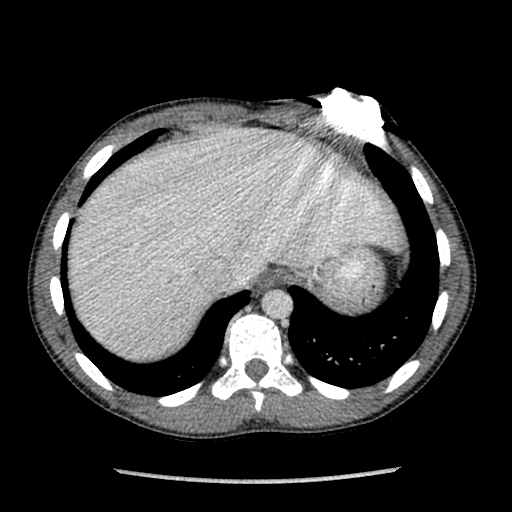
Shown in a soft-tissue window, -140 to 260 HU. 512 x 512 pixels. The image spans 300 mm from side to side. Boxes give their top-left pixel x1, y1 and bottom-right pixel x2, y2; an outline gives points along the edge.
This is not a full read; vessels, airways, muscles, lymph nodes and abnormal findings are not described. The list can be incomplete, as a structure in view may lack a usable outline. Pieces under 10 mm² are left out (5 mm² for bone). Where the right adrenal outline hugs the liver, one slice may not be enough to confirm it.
Transverse CT slice, 12-year-old male, with intravenous and oral contrast.
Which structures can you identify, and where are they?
- Spinal canal: x1=245 y1=359 x2=268 y2=378
- Right lung: outline [242, 292, 247, 293, 249, 300, 228, 319, 219, 351, 206, 373, 187, 387, 161, 395, 132, 391, 112, 380, 82, 349, 69, 316, 71, 313, 81, 329, 111, 356, 134, 366, 149, 366, 179, 354, 192, 341, 205, 316, 217, 302]; outline [154, 131, 157, 131, 158, 133, 150, 143, 140, 151, 130, 155, 123, 160, 105, 175, 88, 193, 85, 192, 86, 187, 92, 177, 116, 153, 139, 138]
- Left lung: outline [369, 144, 385, 153, 407, 173, 421, 199, 437, 248, 437, 293, 425, 334, 411, 354, 392, 372, 373, 383, 343, 387, 313, 375, 296, 355, 289, 337, 294, 311, 291, 289, 300, 288, 336, 316, 357, 319, 382, 308, 402, 287, 412, 263, 412, 243, 398, 205, 368, 162, 365, 147] with a hole [326, 351, 342, 365, 340, 368, 325, 361]
- Esophagus: x1=261 y1=267 x2=282 y2=287
- Liver: outline [229, 127, 263, 128, 299, 135, 336, 168, 369, 182, 397, 224, 401, 236, 398, 249, 393, 252, 376, 244, 357, 242, 313, 267, 268, 262, 254, 279, 209, 302, 191, 336, 180, 348, 146, 363, 126, 360, 89, 333, 74, 307, 69, 254, 76, 220, 104, 182, 126, 164, 181, 136]
- Stomach: outline [355, 246, 365, 246, 377, 254, 386, 272, 381, 299, 364, 312, 341, 313, 329, 306, 306, 284, 288, 276, 289, 270, 318, 268]
- Bones: x1=50 y1=278 x2=63 y2=312; x1=53 y1=214 x2=67 y2=246; outline [78, 354, 81, 354, 87, 358, 98, 369, 109, 384, 110, 387, 108, 389, 93, 380, 84, 371, 76, 359, 76, 356]; outline [107, 146, 111, 147, 111, 152, 108, 158, 96, 171, 86, 176, 84, 174, 84, 169, 88, 162, 95, 154]; outline [193, 386, 196, 386, 197, 388, 194, 394, 185, 402, 173, 406, 165, 405, 162, 403, 162, 398]; outline [250, 314, 270, 320, 277, 329, 281, 345, 280, 362, 289, 377, 301, 387, 298, 393, 288, 395, 277, 387, 261, 385, 260, 381, 268, 372, 269, 367, 259, 357, 254, 357, 244, 364, 244, 371, 253, 382, 251, 387, 240, 388, 224, 399, 212, 392, 214, 384, 232, 365, 229, 345, 230, 329, 236, 320]; x1=254 y1=392 x2=263 y2=408; outline [314, 379, 342, 388, 346, 391, 347, 394, 341, 399, 333, 399, 327, 397, 314, 385, 312, 381]; outline [409, 362, 417, 363, 418, 366, 415, 371, 401, 384, 391, 390, 388, 390, 390, 381, 395, 373, 402, 366]; outline [414, 169, 417, 170, 425, 179, 431, 192, 431, 201, 427, 201, 424, 199, 418, 191, 412, 176, 412, 171]; x1=432 y1=293 x2=447 y2=326; x1=437 y1=231 x2=449 y2=264
- Skin surface: outline [332, 90, 362, 94, 380, 106, 391, 126, 420, 152, 438, 176, 467, 231, 475, 261, 475, 296, 457, 341, 437, 371, 412, 397, 387, 415, 355, 429, 326, 435, 250, 435, 221, 441, 184, 441, 144, 431, 93, 403, 65, 377, 45, 350, 32, 323, 27, 295, 28, 265, 38, 226, 51, 197, 71, 167, 108, 127, 146, 106, 205, 96, 242, 100, 307, 100]